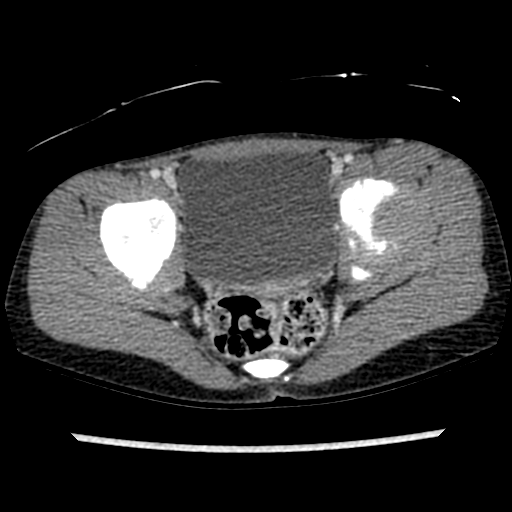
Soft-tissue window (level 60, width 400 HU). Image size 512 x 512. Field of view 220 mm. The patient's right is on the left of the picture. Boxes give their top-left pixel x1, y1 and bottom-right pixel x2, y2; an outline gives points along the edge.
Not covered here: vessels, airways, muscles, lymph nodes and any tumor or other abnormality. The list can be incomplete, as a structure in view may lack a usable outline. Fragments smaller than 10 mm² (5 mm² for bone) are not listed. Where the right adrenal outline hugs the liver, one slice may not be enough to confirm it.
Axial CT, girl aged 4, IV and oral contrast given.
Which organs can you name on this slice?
Urinary bladder and rectum.
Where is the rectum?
Outline [269, 282, 318, 288, 325, 298, 329, 319, 327, 332, 320, 344, 313, 351, 299, 356, 264, 354, 240, 360, 217, 353, 208, 342, 203, 319, 211, 295, 216, 291, 237, 291].
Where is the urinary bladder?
Outline [305, 152, 321, 154, 328, 165, 336, 233, 335, 256, 328, 270, 313, 279, 266, 278, 232, 287, 211, 286, 196, 280, 188, 268, 183, 243, 181, 187, 178, 182, 182, 164, 186, 160, 229, 161].
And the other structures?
Skeleton: outline [154, 198, 163, 200, 173, 212, 175, 240, 169, 256, 162, 262, 153, 279, 140, 289, 133, 286, 132, 281, 108, 259, 100, 237, 100, 224, 102, 215, 109, 206]; x1=244 y1=359 x2=287 y2=377; outline [369, 178, 389, 182, 396, 189, 391, 195, 385, 196, 371, 213, 371, 235, 375, 241, 380, 242, 384, 240, 386, 242, 385, 248, 381, 253, 376, 253, 377, 251, 375, 249, 367, 249, 365, 242, 360, 236, 342, 220, 340, 212, 342, 193, 358, 180, 362, 183, 365, 179]; x1=352 y1=266 x2=370 y2=279
Outer skin contour: outline [260, 132, 410, 138, 444, 149, 469, 165, 488, 192, 510, 250, 510, 303, 494, 340, 474, 355, 390, 385, 324, 399, 255, 404, 198, 403, 161, 397, 44, 363, 21, 349, 6, 314, 4, 292, 27, 226, 36, 209, 54, 188, 71, 176, 102, 164, 203, 140]